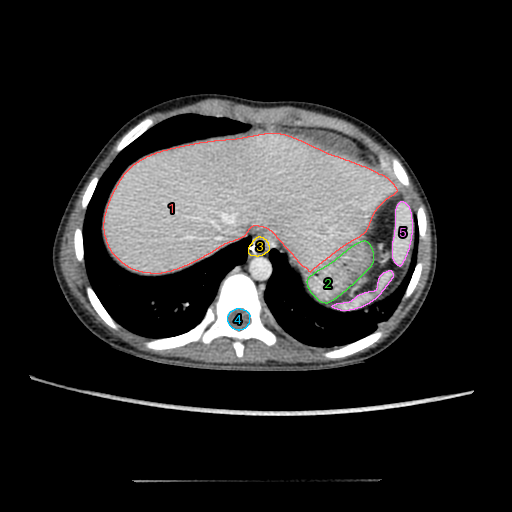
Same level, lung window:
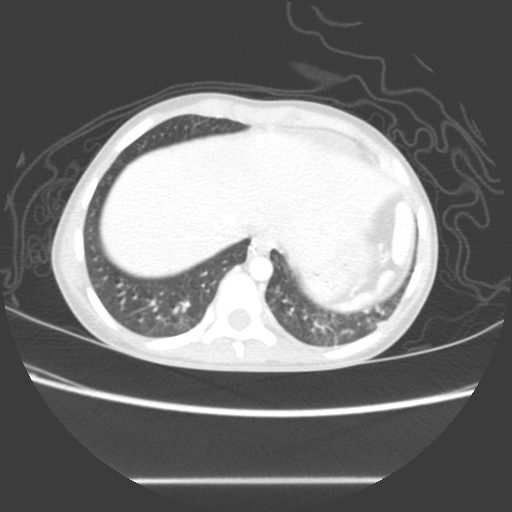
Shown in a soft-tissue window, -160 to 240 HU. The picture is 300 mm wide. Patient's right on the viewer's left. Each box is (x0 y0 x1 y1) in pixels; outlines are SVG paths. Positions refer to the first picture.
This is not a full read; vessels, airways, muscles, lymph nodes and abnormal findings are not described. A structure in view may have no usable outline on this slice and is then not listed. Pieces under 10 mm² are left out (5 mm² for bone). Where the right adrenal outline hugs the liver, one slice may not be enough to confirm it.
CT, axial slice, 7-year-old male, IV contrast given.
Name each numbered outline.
1: liver
2: stomach
3: esophagus
4: spinal canal
5: spleen
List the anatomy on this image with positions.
[{"structure": "right lung", "location": ["outline M182 114L228 118L248 127L236 133L211 135L162 147L127 165L113 184L101 213L99 229L106 254L130 274L160 277L186 270L241 240L248 239L249 244L245 260L221 279L197 324L177 335L147 337L121 325L96 294L84 258V220L100 179L116 157L157 124Z"]},
{"structure": "liver", "location": ["outline M264 133L285 134L365 166L387 177L397 191L376 209L363 234L310 272L270 230L257 225L244 236L203 257L161 273L132 269L111 252L104 235V215L116 185L133 164L170 148Z"]},
{"structure": "spinal canal", "location": ["(227 308 250 330)"]},
{"structure": "esophagus", "location": ["(248 236 269 256)"]},
{"structure": "left lung", "location": ["outline M273 249L286 257L304 292L312 300L326 309L341 313L359 310L367 312L373 305L391 295L406 277L407 281L392 313L379 321L367 335L341 345H309L292 336L279 324L264 299L273 269L270 260Z"]},
{"structure": "stomach", "location": ["outline M363 240L370 244L373 251V262L371 266L336 298L327 303L319 301L307 286L306 281L308 277L333 261L348 248Z"]},
{"structure": "spleen", "location": ["outline M388 270L392 271L393 277L381 293L369 303L361 307L349 310H340L331 306L336 303L348 302L359 294L375 290L377 287L379 276L383 272Z", "(392 201 412 266)"]},
{"structure": "skeleton", "location": ["(74 229 83 259)", "(82 178 97 206)", "outline M88 289H90L94 293L111 319L115 326L114 327L106 323L96 311L90 301Z", "outline M146 120H150L151 123L144 131L125 146L118 149V145L123 138L134 128Z", "outline M209 309L212 311L213 319L203 328L201 335L198 339L177 347L167 349H154L148 346V344L151 342L179 336L193 330L204 320Z", "outline M237 274L246 277L255 287L260 305V322L275 338V341L270 345L254 337L238 338L220 335L207 343L202 339L218 317L217 304L224 282L230 276Z with a hole M237 307L247 310L252 319L251 323L239 332L227 323L228 312Z", "(234 342 243 356)", "outline M376 333L380 334L379 337L373 343L360 350L342 357H328L326 355L330 352L339 350Z", "(393 160 408 185)", "(407 264 421 295)", "(417 208 426 236)"]},
{"structure": "outer skin contour", "location": ["outline M197 94L327 106L373 128L408 164L431 211L436 238L435 268L417 313L379 353L350 365L298 371L185 367L118 350L96 336L75 314L60 288L52 257L58 226L74 191L101 151L129 121L164 102Z"]}]